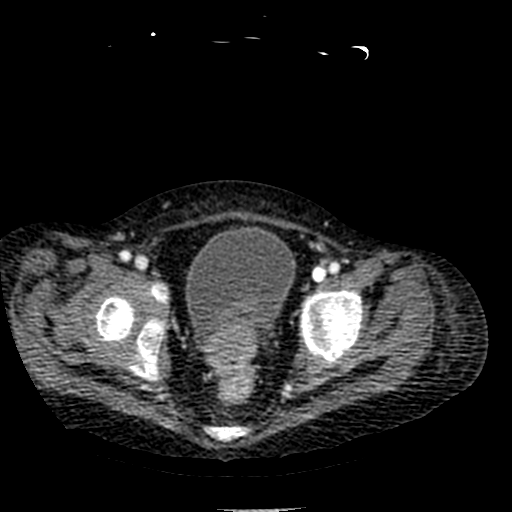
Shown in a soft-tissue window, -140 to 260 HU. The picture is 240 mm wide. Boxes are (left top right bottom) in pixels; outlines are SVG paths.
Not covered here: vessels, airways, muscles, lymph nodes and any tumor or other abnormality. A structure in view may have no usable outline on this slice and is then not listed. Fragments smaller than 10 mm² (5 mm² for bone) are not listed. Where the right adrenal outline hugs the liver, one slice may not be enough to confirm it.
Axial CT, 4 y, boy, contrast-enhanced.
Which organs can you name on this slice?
Right femoral head, urinary bladder and rectum.
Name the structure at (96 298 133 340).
Right femoral head.
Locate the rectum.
Outline M234 322L248 324L256 334L257 345L252 359L255 368L252 391L246 401L231 405L224 403L218 397L217 378L208 365L202 349L209 336Z.
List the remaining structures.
Urinary bladder: outline M240 227L265 230L290 249L294 274L289 290L277 317L269 325H256L244 318H236L200 335L192 325L186 303L190 265L211 239Z
Other bones: outline M152 320L157 322L161 326L163 339L156 353V376L154 379H149L136 374L131 369V367L137 366L142 371L145 369L144 364L146 361L138 348L137 340L140 333L144 329L145 324Z; (152 285 168 301); (209 428 244 438); outline M343 290L352 292L359 297L361 320L354 342L344 349L341 355L329 361L321 354L313 353L308 348L302 334V314L305 303L312 296L321 292Z
Outer skin contour: outline M212 180H245L283 188L315 202L371 236L428 250L450 262L473 288L487 325V352L473 382L429 413L408 423L334 447L276 458L222 461L168 457L124 447L66 424L53 411L32 379L1 302V234L40 221H104L161 192Z